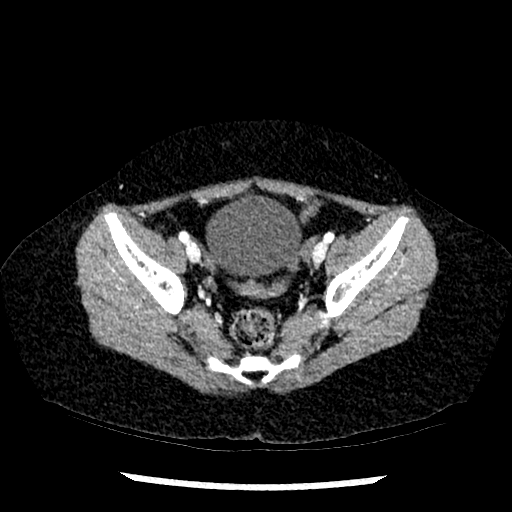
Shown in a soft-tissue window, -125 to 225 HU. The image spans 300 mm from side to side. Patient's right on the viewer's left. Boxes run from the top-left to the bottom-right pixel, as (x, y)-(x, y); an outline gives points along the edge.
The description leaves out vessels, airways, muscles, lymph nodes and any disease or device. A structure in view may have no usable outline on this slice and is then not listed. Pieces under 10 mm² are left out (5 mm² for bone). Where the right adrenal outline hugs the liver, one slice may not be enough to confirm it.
Axial CT, female, 8 years old, contrast-enhanced.
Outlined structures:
The large intestine is at outline (304, 240) (303, 250) (299, 262) (299, 279) (295, 285) (283, 295) (264, 301) (253, 301) (234, 294) (224, 284) (222, 280) (223, 276) (227, 276) (238, 281) (247, 279) (266, 281) (277, 277) (295, 258); outline (315, 196) (319, 196) (326, 203) (306, 224) (302, 225) (299, 220) (300, 209) (308, 200); about 7.2 cm² on this slice. Urinary bladder at outline (248, 195) (265, 196) (279, 202) (292, 212) (301, 230) (300, 244) (293, 258) (282, 270) (268, 277) (249, 277) (227, 269) (214, 258) (206, 238) (206, 227) (211, 216) (229, 202); about 21.1 cm² on this slice. Rectum at outline (250, 308) (268, 308) (275, 316) (275, 339) (267, 349) (246, 349) (237, 345) (229, 334) (228, 329) (234, 315) (239, 310); about 5.9 cm² on this slice. Gonads (ovaries): outline (191, 234) (194, 235) (204, 245) (213, 258) (218, 267) (218, 270) (215, 273) (203, 265) (201, 249) (199, 245) (193, 240); (302, 234)-(320, 264); about 2.1 cm² on this slice. Skeleton: outline (109, 213) (114, 213) (117, 216) (126, 233) (143, 253) (173, 272) (179, 279) (184, 291) (184, 298) (182, 306) (177, 313) (166, 311) (126, 265) (113, 242) (104, 217); outline (294, 354) (299, 356) (297, 366) (279, 371) (269, 381) (266, 382) (262, 380) (268, 374) (267, 369) (242, 370) (240, 373) (241, 375) (250, 382) (245, 383) (237, 379) (230, 373) (213, 370) (209, 366) (208, 361) (209, 358) (214, 357) (230, 368) (237, 368) (240, 365) (243, 358) (247, 356) (253, 356) (263, 357) (275, 366) (281, 364); outline (402, 216) (408, 220) (397, 247) (387, 263) (356, 294) (339, 315) (332, 317) (321, 316) (321, 314) (328, 312) (325, 296) (330, 282) (338, 274) (365, 257). The outer skin contour is at outline (270, 116) (319, 122) (348, 134) (386, 160) (424, 195) (510, 250) (510, 298) (489, 358) (470, 393) (460, 402) (422, 421) (335, 441) (294, 445) (159, 437) (94, 420) (48, 400) (30, 375) (16, 343) (1, 298) (1, 264) (29, 234) (164, 136) (213, 120).